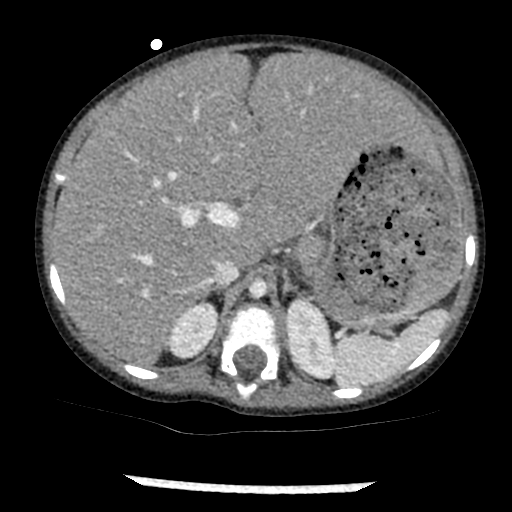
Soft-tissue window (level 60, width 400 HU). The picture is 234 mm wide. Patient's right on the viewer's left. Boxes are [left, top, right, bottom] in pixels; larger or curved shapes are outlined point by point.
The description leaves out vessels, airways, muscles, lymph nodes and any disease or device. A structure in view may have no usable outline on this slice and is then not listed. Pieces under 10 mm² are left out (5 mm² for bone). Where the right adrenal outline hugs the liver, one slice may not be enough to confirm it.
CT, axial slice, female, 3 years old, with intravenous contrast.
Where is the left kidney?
Outline 296,297 314,305 327,322 331,335 334,362 333,374 328,379 311,376 301,369 292,358 288,344 286,316 291,300.
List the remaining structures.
- Liver: outline 282,52 321,56 375,76 397,88 424,116 439,149 441,162 399,139 366,139 351,152 319,218 222,290 182,309 169,324 161,351 153,364 136,365 114,356 78,323 53,257 56,204 83,142 115,101 149,76 190,60 220,53 242,54 254,73 266,56
- Right kidney: [168, 302, 217, 359]
- Left adrenal gland: outline 284,267 286,268 292,283 309,301 303,299 291,291 288,291 285,300 281,301 281,291 284,282 281,270
- Pancreas: [292, 233, 328, 277]
- Stomach: outline 379,139 408,146 449,177 461,205 463,257 455,283 433,304 391,325 356,328 343,325 329,316 312,295 311,284 328,253 328,210 344,170 361,145
- Spleen: outline 435,308 447,311 445,323 427,346 408,363 374,383 357,386 338,384 335,353 338,340 347,335 360,333 392,340 424,312
- Skeleton: [50, 265, 64, 302]; [125, 365, 156, 378]; outline 250,308 264,310 273,321 273,330 271,333 274,336 272,343 276,347 278,355 275,377 272,379 263,379 261,377 261,373 267,364 267,355 255,343 246,343 233,353 232,361 236,369 235,375 224,371 221,367 224,342 231,333 231,325 239,312 247,311; [237, 384, 256, 397]; [334, 387, 361, 398]; outline 437,339 439,340 439,343 434,352 424,362 409,369 409,366 414,360 432,341; [465, 236, 475, 265]
- Outer skin contour: outline 238,34 282,34 326,40 362,50 387,62 416,83 438,106 457,132 475,170 483,204 485,261 474,310 458,342 442,364 420,384 381,405 342,414 266,418 243,415 206,403 144,399 115,386 88,367 62,338 46,307 36,268 36,206 46,165 68,124 100,91 146,58 175,45